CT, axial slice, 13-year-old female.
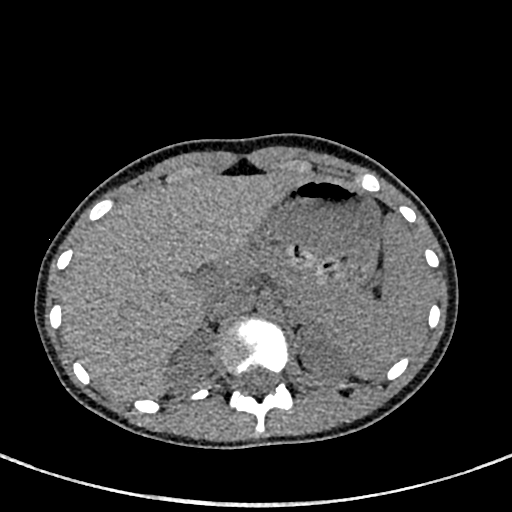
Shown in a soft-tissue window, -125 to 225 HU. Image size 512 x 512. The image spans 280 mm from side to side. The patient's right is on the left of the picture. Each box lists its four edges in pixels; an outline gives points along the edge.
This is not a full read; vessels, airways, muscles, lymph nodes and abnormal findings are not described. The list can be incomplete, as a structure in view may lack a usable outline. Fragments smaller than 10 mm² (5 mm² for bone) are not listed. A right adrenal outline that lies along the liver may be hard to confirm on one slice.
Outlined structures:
Spinal canal at left=238, top=368, right=277, bottom=395. Liver: outline (284, 172) (297, 172) (299, 175) (274, 197) (251, 226) (239, 248) (232, 254) (202, 261) (195, 267) (191, 280) (205, 300) (206, 315) (202, 323) (171, 352) (166, 366) (165, 395) (122, 399) (106, 391) (70, 348) (62, 316) (63, 293) (76, 251) (86, 234) (128, 199) (161, 185) (199, 177). Spleen: outline (393, 213) (401, 216) (415, 231) (429, 270) (432, 289) (427, 328) (419, 343) (382, 375) (362, 379) (351, 371) (346, 354) (333, 335) (367, 319) (380, 303) (384, 223). Stomach at outline (309, 174) (348, 182) (369, 193) (379, 204) (381, 237) (378, 261) (371, 279) (361, 292) (345, 291) (321, 283) (289, 260) (255, 245) (251, 240) (252, 229) (276, 198) (295, 180). Pancreas: outline (267, 254) (287, 262) (322, 286) (369, 298) (375, 303) (375, 307) (365, 317) (330, 334) (306, 323) (292, 323) (288, 318) (280, 281) (259, 260) (261, 256). Right kidney at left=168, top=328, right=214, bottom=393. Left kidney at left=299, top=327, right=346, bottom=380. The bones are at left=50, top=306, right=61, bottom=327; left=57, top=250, right=71, bottom=268; left=74, top=363, right=89, bottom=383; left=90, top=200, right=111, bottom=219; left=135, top=400, right=157, bottom=412; left=192, top=389, right=207, bottom=399; outline (281, 384) (289, 393) (291, 398) (291, 406) (287, 409) (279, 407) (269, 408) (263, 417) (262, 431) (258, 431) (256, 429) (258, 419) (254, 413) (239, 410) (230, 404) (234, 392) (238, 392) (243, 396) (249, 396) (260, 404) (269, 394) (273, 395) (276, 392) (276, 388); left=238, top=320, right=287, bottom=371; left=362, top=174, right=379, bottom=191; left=388, top=359, right=407, bottom=379; left=400, top=207, right=415, bottom=221; left=425, top=250, right=438, bottom=266; left=428, top=306, right=439, bottom=326. The skin surface is at outline (282, 133) (326, 138) (369, 156) (402, 181) (435, 218) (455, 263) (457, 315) (449, 344) (434, 371) (406, 401) (375, 423) (346, 435) (307, 443) (242, 449) (184, 447) (138, 435) (87, 409) (66, 390) (56, 375) (35, 320) (38, 273) (57, 232) (99, 184) (154, 150) (189, 140).